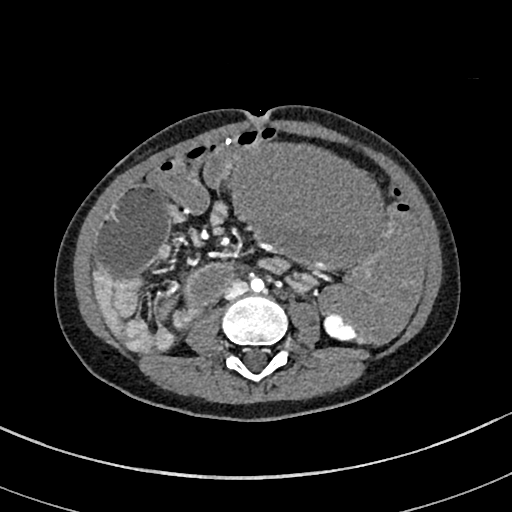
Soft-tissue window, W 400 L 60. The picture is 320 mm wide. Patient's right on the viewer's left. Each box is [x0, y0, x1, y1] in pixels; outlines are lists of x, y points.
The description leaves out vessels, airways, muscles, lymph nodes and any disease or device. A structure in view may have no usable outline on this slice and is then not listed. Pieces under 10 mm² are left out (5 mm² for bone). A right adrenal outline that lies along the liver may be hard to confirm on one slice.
Pediatric CT, axial slice, 9-year-old girl, contrast given.
Structures:
| Label | Position |
|---|---|
| Small bowel | outline 136,184 158,192 186,218 170,229 168,255 146,271 137,299 137,315 151,334 159,328 158,305 165,297 179,292 195,268 212,262 241,263 247,268 245,276 232,281 220,301 194,319 170,349 147,356 128,350 110,332 98,309 90,275 93,243 106,212; [188, 226, 202, 246]; outline 216,200 221,200 226,204 226,215 224,224 225,233 223,235 215,235 212,232 210,216 212,206; outline 265,257 281,258 287,261 290,264 290,266 285,272 281,274 274,273 256,264 258,259; outline 294,272 306,273 317,279 318,283 307,291 297,291 290,287 285,281 285,278; area 57.1 cm² |
| Large bowel | outline 263,127 276,128 276,138 246,148 231,161 225,173 225,188 207,188 209,204 203,213 195,213 176,204 144,178 151,168 178,154; outline 390,182 405,192 418,216 426,246 426,275 419,301 403,329 387,343 376,346 338,312 324,315 319,308 319,298 324,288 341,283 351,269 364,263 377,249 385,229; area 53.2 cm² |
| Stomach | outline 272,143 297,143 317,148 357,169 374,183 383,202 383,226 375,248 364,260 342,269 305,265 274,248 244,217 230,193 228,171 243,153; area 57.4 cm² |
| Left kidney | outline 333,313 339,315 347,324 353,328 357,333 357,336 361,338 363,342 358,343 358,339 356,337 348,340 342,340 332,337 325,330 323,323 325,318; area 2.5 cm² |
| Bone | outline 249,297 265,298 282,309 286,320 286,328 283,335 277,341 271,344 240,344 232,341 224,331 223,319 229,308 239,300; outline 281,351 287,353 286,362 257,381 242,375 237,370 229,368 226,365 226,360 230,356 233,356 236,357 252,374 257,375 261,373 272,359 |
| Body surface (skin) | outline 285,105 322,108 361,124 399,150 429,184 449,222 459,262 459,308 446,338 417,366 370,396 334,409 262,423 210,419 163,409 134,399 97,378 67,342 54,301 58,251 80,205 126,155 179,120 223,108 262,113 |